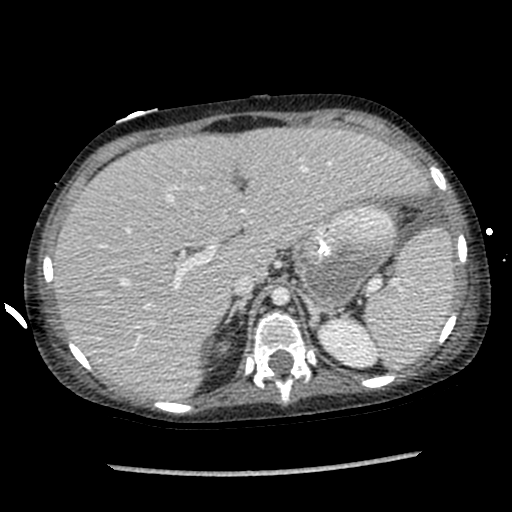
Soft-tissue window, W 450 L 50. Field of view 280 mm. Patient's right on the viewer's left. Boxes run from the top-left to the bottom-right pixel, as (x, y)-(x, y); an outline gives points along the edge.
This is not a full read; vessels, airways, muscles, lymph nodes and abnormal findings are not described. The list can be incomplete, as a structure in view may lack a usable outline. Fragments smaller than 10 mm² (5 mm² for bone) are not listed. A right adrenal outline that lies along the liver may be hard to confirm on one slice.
Pediatric CT, axial slice, girl aged 8, with intravenous and oral contrast.
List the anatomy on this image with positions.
Liver: outline (261, 128) (343, 129) (377, 138) (403, 154) (429, 182) (434, 193) (427, 196) (378, 196) (346, 203) (318, 220) (293, 243) (276, 247) (262, 280) (233, 297) (216, 328) (201, 346) (199, 364) (204, 371) (203, 377) (189, 399) (155, 400) (123, 389) (93, 365) (68, 331) (58, 308) (54, 263) (68, 212) (99, 171) (135, 148) (170, 138) (236, 138). The right adrenal gland is at (223, 296)-(248, 324). Spinal canal at (268, 350)-(293, 373). Stomach at outline (367, 201) (386, 205) (395, 216) (398, 232) (395, 248) (345, 303) (335, 306) (321, 303) (303, 285) (292, 259) (292, 249) (329, 217). The left adrenal gland is at outline (297, 290) (302, 291) (319, 306) (325, 308) (339, 308) (340, 311) (337, 314) (320, 312) (317, 326) (315, 329) (312, 329) (308, 325) (308, 321) (311, 315) (310, 310) (306, 302) (297, 292). The left kidney is at (317, 318)-(378, 368). Spleen: outline (437, 225) (447, 230) (451, 241) (454, 266) (451, 307) (429, 348) (408, 366) (391, 369) (382, 359) (364, 320) (366, 304) (390, 281) (406, 243) (420, 231). Skeleton: (43, 257)-(53, 281); (69, 344)-(89, 368); (156, 402)-(189, 412); outline (274, 313) (282, 316) (286, 315) (294, 320) (303, 342) (304, 354) (311, 350) (314, 354) (315, 362) (311, 363) (305, 357) (304, 361) (310, 372) (309, 377) (307, 380) (305, 374) (296, 377) (291, 372) (294, 362) (293, 356) (289, 351) (278, 348) (268, 356) (269, 359) (267, 361) (268, 367) (274, 374) (263, 377) (261, 380) (263, 387) (261, 387) (254, 381) (254, 376) (257, 373) (256, 363) (253, 363) (252, 370) (247, 373) (246, 360) (249, 355) (254, 353) (256, 330) (260, 321); (276, 380)-(291, 401); (363, 375)-(393, 387); (431, 167)-(445, 189); (439, 315)-(455, 342); (457, 235)-(466, 261). The outer skin contour is at outline (312, 93) (357, 96) (394, 111) (431, 144) (462, 184) (485, 234) (491, 288) (487, 328) (473, 358) (449, 378) (393, 401) (315, 415) (230, 423) (172, 423) (149, 419) (98, 405) (63, 385) (44, 362) (24, 320) (24, 269) (40, 212) (54, 186) (81, 150) (118, 120) (143, 110) (255, 96).